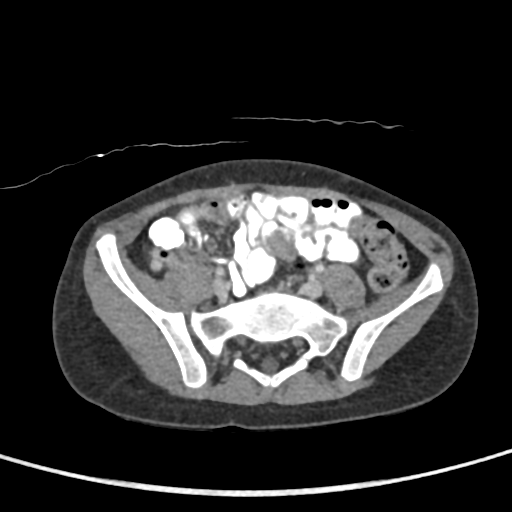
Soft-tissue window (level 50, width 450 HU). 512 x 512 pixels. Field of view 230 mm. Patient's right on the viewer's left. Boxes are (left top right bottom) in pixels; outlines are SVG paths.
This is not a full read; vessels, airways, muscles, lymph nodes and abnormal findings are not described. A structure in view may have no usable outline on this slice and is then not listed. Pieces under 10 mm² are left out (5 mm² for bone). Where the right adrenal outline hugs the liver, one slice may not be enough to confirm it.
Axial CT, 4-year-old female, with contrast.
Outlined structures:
The small intestine is at outline M251 189L285 195L346 197L357 201L363 212L349 218L346 230L360 246L363 262L358 265L335 260L309 262L297 256L279 265L263 285L235 298L224 264L182 259L174 249L160 247L148 239V227L156 218L201 198Z; 28.6 cm². Large intestine: (151 248 173 262); (290 258 308 272); outline M359 215L385 218L394 227L397 232L396 236L403 242L407 250L410 263L407 275L397 287L389 292L376 293L367 280L368 269L373 264L359 241L349 230L351 219Z; 7.0 cm². Bones: outline M106 234L115 238L121 264L139 292L156 307L167 312L182 314L191 342L205 366V380L199 386L191 387L185 383L178 361L159 327L115 284L106 271L96 245Z; outline M269 293L308 300L345 322L344 333L326 353L311 357L302 369L277 385L261 383L237 367L235 362L239 360L250 370L273 376L292 366L307 352L310 344L304 337L295 335L275 341H260L236 334L228 337L220 351L214 354L196 334L191 323L195 313L212 312Z; outline M433 265L439 270L442 281L441 288L415 302L389 321L380 331L369 349L360 375L353 380L346 379L342 374L344 359L359 327L368 321L387 314L404 302L414 292Z. Skin surface: outline M234 158L295 160L338 170L421 208L455 235L467 255L475 281L477 329L467 362L445 391L424 405L378 419L311 429L248 431L231 428L173 429L137 423L105 411L72 387L56 355L52 314L58 281L79 230L101 210L152 184L196 166Z.